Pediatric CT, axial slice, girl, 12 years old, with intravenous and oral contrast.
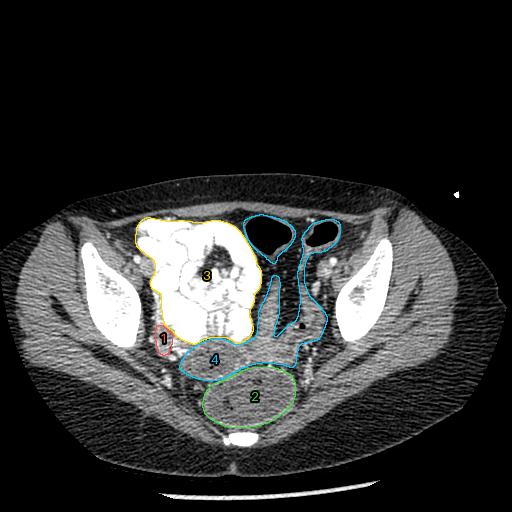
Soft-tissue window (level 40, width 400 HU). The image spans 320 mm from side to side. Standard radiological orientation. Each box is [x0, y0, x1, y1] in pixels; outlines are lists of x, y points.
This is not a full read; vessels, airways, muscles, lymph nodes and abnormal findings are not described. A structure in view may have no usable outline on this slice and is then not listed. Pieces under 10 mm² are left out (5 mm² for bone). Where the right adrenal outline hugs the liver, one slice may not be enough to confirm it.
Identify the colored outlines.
1: gonad (ovary)
2: rectum
3: small intestine
4: large intestine
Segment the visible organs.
[{"structure": "small intestine", "location": ["outline 146,217 167,221 220,220 241,232 261,270 261,283 249,313 253,331 247,339 235,342 226,337 210,337 192,344 177,337 164,324 160,294 150,286 155,271 154,261 135,243 136,227"], "area": "46.7 cm²"},
{"structure": "large intestine", "location": ["outline 325,219 339,222 339,237 327,250 311,253 304,267 307,291 327,316 319,339 298,347 293,367 256,363 217,380 198,379 184,373 179,368 180,362 197,344 216,338 240,344 255,336 258,311 273,275 278,276 280,282 279,314 273,334 276,336 296,319 300,303 297,271 303,253 301,238 312,223", "[243, 214, 295, 263]"], "area": "35.6 cm²"},
{"structure": "rectum", "location": ["outline 252,367 274,367 290,374 295,382 295,396 291,405 275,419 256,426 229,427 210,419 202,407 204,394 209,386"], "area": "17.3 cm²"},
{"structure": "gonad (ovary)", "location": ["[155, 325, 172, 355]"], "area": "1.7 cm²"},
{"structure": "bones", "location": ["outline 86,242 89,242 101,259 124,277 138,294 140,322 136,339 131,346 121,347 109,340 96,327 90,315 81,257 81,250", "[224, 432, 257, 446]", "outline 383,239 391,244 392,250 391,273 383,309 375,323 364,335 356,340 348,341 342,336 335,316 338,294 365,265 376,246"]},
{"structure": "skin surface", "location": ["outline 272,172 323,176 388,188 471,248 492,274 503,305 499,332 479,379 460,407 444,420 390,449 336,467 272,478 187,478 139,471 104,460 81,442 58,417 22,359 1,297 1,248 66,206 85,198 178,178"]}]